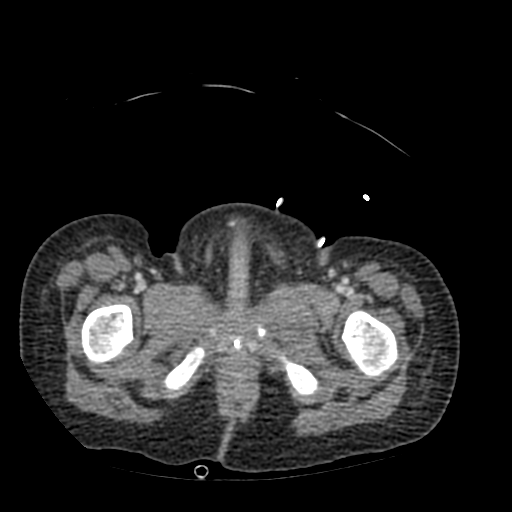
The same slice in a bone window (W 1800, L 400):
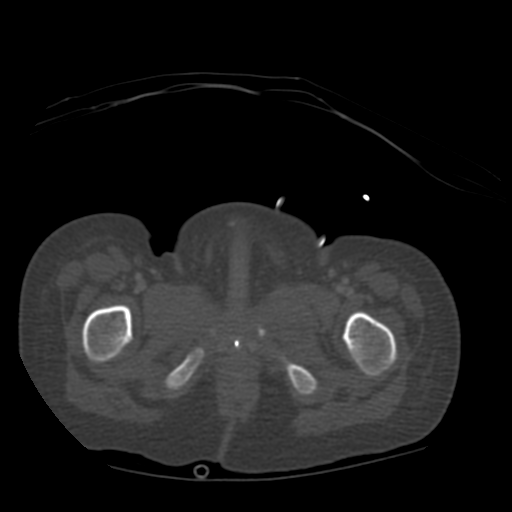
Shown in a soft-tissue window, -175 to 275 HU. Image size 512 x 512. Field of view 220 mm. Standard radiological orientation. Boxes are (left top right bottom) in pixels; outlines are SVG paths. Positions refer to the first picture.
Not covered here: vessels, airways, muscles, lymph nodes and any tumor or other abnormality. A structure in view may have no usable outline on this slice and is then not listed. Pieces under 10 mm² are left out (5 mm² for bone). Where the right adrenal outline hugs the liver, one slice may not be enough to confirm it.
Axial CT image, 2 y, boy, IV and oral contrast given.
Anatomy:
| Organ or tissue | Where |
|---|---|
| Right proximal femur | outline M120 304L126 305L129 308L132 338L114 357L106 361L93 362L86 355L82 343L84 322L91 312L100 308Z; 4.3 cm² |
| Left proximal femur | outline M357 311L363 312L377 320L386 326L393 335L396 347L395 359L386 370L378 375L368 374L361 369L354 360L347 344L342 339L347 320Z; 4.5 cm² |
| Other bones | outline M196 348H201L203 350V356L191 376L183 385L177 389L169 388L165 383V380L169 373L179 365L188 354Z; outline M283 358L288 362L302 366L313 376L317 383L316 388L312 393L301 394L297 391L288 376L287 370L285 368L286 363Z |
| Skin surface | outline M229 203L256 204L283 211L329 238L365 236L396 241L419 251L434 265L455 307L459 359L449 402L440 419L426 434L400 447L323 465L268 473H241L206 463L165 464L124 451L93 447L80 440L61 421L32 379L19 343L22 286L29 264L40 246L70 222L87 216L117 214L135 220L157 246L165 247L196 214Z |